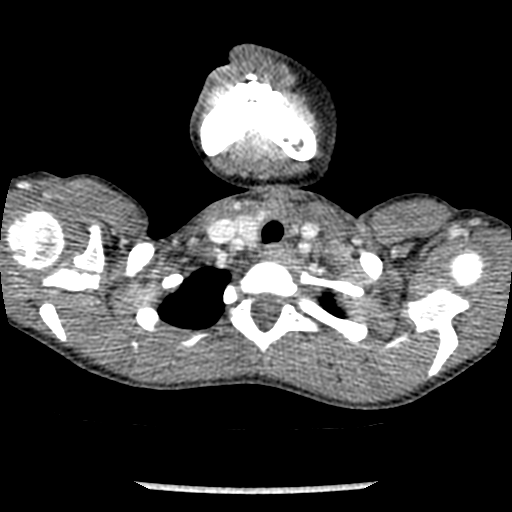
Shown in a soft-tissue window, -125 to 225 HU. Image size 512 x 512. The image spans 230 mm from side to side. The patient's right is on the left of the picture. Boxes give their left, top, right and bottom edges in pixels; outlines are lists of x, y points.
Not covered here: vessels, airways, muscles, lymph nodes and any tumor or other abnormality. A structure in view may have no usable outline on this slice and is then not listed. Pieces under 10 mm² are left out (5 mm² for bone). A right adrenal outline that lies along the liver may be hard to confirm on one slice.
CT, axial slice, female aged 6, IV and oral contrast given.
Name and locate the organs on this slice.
Spinal canal: left=251, top=295, right=280, bottom=328
Right lung: outline (206, 265) (224, 269) (230, 275) (230, 280) (223, 291) (224, 310) (222, 315) (213, 325) (205, 329) (186, 329) (166, 323) (158, 313) (162, 301) (175, 291) (193, 271); 6.5 cm²
Esophagus: left=263, top=243, right=289, bottom=260
Bones: left=8, top=211, right=63, bottom=268; outline (45, 303) (49, 303) (54, 307) (58, 319) (60, 320) (60, 324) (64, 331) (65, 339) (60, 339) (46, 324) (40, 315) (40, 308); left=43, top=268, right=99, bottom=290; outline (93, 225) (96, 225) (99, 229) (102, 253) (104, 257) (104, 263) (102, 270) (100, 272) (76, 267) (73, 259) (75, 256) (82, 254) (86, 250) (90, 240) (90, 228); left=127, top=243, right=153, bottom=275; left=137, top=307, right=157, bottom=330; left=162, top=273, right=182, bottom=288; outline (251, 82) (265, 85) (272, 92) (278, 93) (281, 96) (279, 103) (285, 109) (304, 125) (306, 120) (311, 124) (309, 128) (315, 141) (315, 151) (311, 157) (302, 161) (291, 156) (263, 129) (261, 117) (246, 123) (233, 140) (216, 153) (208, 155) (204, 151) (200, 136) (204, 118) (213, 112) (237, 85); left=224, top=286, right=236, bottom=303; outline (245, 299) (251, 301) (250, 317) (256, 327) (262, 332) (267, 332) (273, 327) (286, 304) (292, 306) (296, 312) (311, 321) (315, 325) (316, 329) (289, 330) (271, 341) (266, 347) (262, 348) (232, 323) (232, 309) (237, 307); left=241, top=261, right=296, bottom=296; outline (302, 300) (309, 300) (317, 304) (326, 312) (336, 318) (347, 319) (360, 325) (363, 325) (366, 329) (365, 336) (360, 339) (357, 342) (357, 344) (349, 341) (349, 338) (339, 330) (320, 321) (304, 311) (300, 307) (299, 303); outline (304, 274) (311, 278) (328, 282) (347, 281) (352, 285) (360, 287) (363, 293) (360, 296) (354, 298) (349, 294) (345, 294) (342, 291) (337, 290) (328, 285) (318, 285) (316, 283) (315, 284) (303, 282) (302, 276); left=360, top=253, right=382, bottom=278; outline (438, 289) (444, 289) (458, 296) (462, 300) (465, 300) (468, 306) (450, 319) (450, 325) (457, 336) (457, 345) (441, 367) (434, 374) (430, 375) (429, 370) (439, 348) (440, 332) (436, 327) (419, 331) (410, 316) (409, 310) (412, 302) (421, 301) (427, 295); left=452, top=254, right=482, bottom=285
Skin surface: outline (250, 44) (293, 58) (315, 73) (328, 88) (336, 108) (337, 133) (322, 188) (334, 202) (346, 209) (359, 211) (395, 196) (422, 193) (485, 212) (510, 224) (511, 278) (507, 300) (510, 304) (493, 345) (460, 374) (410, 403) (388, 409) (358, 410) (259, 385) (181, 390) (134, 387) (89, 372) (27, 335) (11, 321) (1, 304) (1, 207) (10, 188) (20, 177) (33, 172) (97, 176) (130, 195) (160, 232) (179, 227) (222, 193) (221, 182) (195, 150) (190, 122) (200, 91) (210, 74) (233, 50)